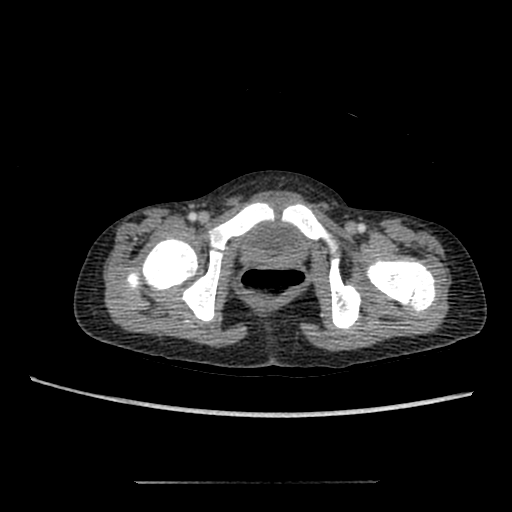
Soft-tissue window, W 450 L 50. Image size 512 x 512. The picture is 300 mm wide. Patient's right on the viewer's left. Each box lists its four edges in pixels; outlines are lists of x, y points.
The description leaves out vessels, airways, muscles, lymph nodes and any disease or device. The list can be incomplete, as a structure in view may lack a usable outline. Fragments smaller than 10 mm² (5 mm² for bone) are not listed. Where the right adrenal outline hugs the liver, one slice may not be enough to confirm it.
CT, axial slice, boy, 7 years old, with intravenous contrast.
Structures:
[{"structure": "right proximal femur", "location": ["left=127, top=273, right=137, bottom=285", "outline (168, 239) (181, 240) (192, 248) (196, 257) (196, 269) (186, 279) (177, 284) (165, 288) (155, 288) (152, 287) (144, 277) (142, 265) (152, 248) (159, 242)"], "area": "about 7.5 cm² on this slice"},
{"structure": "rectum", "location": ["outline (252, 265) (302, 267) (309, 273) (311, 281) (294, 299) (261, 316) (240, 300) (234, 291) (234, 281) (240, 270) (245, 266)"], "area": "about 9.9 cm² on this slice"},
{"structure": "urinary bladder", "location": ["outline (268, 221) (288, 223) (301, 233) (308, 247) (308, 255) (303, 262) (299, 264) (244, 264) (242, 262) (241, 251) (246, 237) (255, 226)"], "area": "about 8.4 cm² on this slice"},
{"structure": "left proximal femur", "location": ["outline (380, 261) (411, 262) (424, 266) (433, 280) (434, 298) (431, 303) (423, 309) (418, 309) (396, 300) (376, 287) (372, 283) (367, 270) (371, 265)"], "area": "about 8.1 cm² on this slice"},
{"structure": "other bones", "location": ["outline (212, 250) (221, 253) (222, 256) (220, 260) (220, 272) (214, 297) (214, 315) (210, 320) (204, 321) (195, 315) (193, 310) (182, 299) (182, 297) (184, 291) (204, 276) (208, 271) (210, 252)", "outline (255, 203) (266, 204) (273, 211) (273, 219) (261, 220) (242, 234) (229, 237) (226, 240) (223, 249) (214, 247) (211, 244) (210, 232) (216, 227) (231, 219) (247, 206)", "outline (296, 204) (305, 206) (311, 211) (317, 221) (328, 234) (329, 238) (335, 242) (335, 245) (338, 249) (336, 252) (330, 250) (325, 245) (320, 244) (316, 239) (308, 237) (293, 223) (282, 219) (283, 211) (289, 206) (293, 206)", "outline (336, 258) (338, 259) (337, 268) (342, 283) (345, 286) (349, 285) (353, 287) (359, 294) (360, 299) (358, 317) (347, 328) (340, 328) (336, 326) (332, 320) (332, 297) (329, 273) (332, 265) (332, 260)"]},
{"structure": "outer skin contour", "location": ["outline (264, 170) (303, 174) (326, 185) (357, 208) (400, 212) (445, 228) (465, 248) (479, 276) (486, 303) (481, 328) (466, 339) (437, 349) (349, 367) (310, 369) (228, 369) (175, 361) (109, 345) (91, 337) (81, 328) (74, 312) (76, 283) (90, 248) (108, 227) (146, 206) (197, 198) (239, 176)"]}]